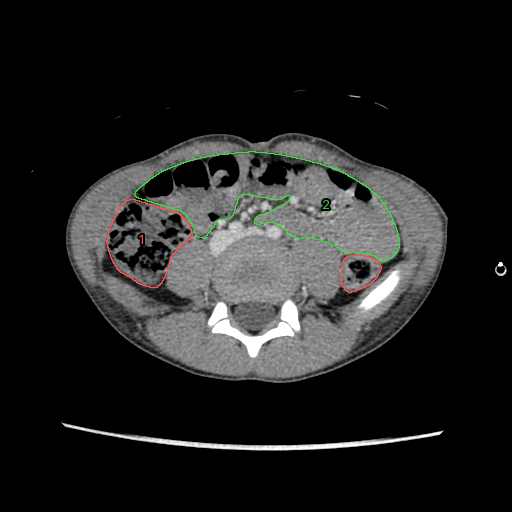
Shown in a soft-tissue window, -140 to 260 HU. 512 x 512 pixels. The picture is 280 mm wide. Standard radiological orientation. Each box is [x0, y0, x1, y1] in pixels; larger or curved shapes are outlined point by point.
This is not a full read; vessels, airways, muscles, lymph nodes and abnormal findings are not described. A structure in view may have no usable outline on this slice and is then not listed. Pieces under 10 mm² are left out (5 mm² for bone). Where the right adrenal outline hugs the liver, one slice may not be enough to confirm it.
Transverse CT slice, 7-year-old male, contrast-enhanced.
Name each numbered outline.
1: large intestine
2: small intestine
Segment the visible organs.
Small intestine: outline 248,151 317,162 339,170 368,187 384,203 393,219 399,237 397,252 380,261 366,253 344,252 312,237 296,238 273,222 254,223 256,216 285,203 289,195 276,200 241,195 233,215 219,219 204,238 195,235 192,224 181,211 134,195 150,178 177,164 210,155; 47.5 cm²
Large intestine: outline 129,199 179,213 192,232 191,238 172,255 166,274 157,287 137,283 120,272 108,251 106,240 112,220 119,207; [341, 255, 381, 292]; 19.0 cm²
Bones: outline 287,301 290,301 297,310 299,329 295,330 292,336 278,336 265,341 260,346 254,357 248,353 246,346 240,340 227,334 213,332 213,327 208,323 216,305 218,303 222,303 225,305 227,313 224,318 229,321 232,327 244,335 263,335 267,331 275,328 283,320 280,317 281,310 282,306; outline 394,271 396,273 395,275 397,281 392,290 384,298 370,308 366,308 363,306 362,302 369,293
Skin surface: outline 287,133 322,138 362,160 403,174 438,202 447,221 445,256 431,291 415,314 388,341 363,357 333,371 293,382 203,377 166,363 129,342 94,305 70,263 66,227 77,200 93,183 113,170 149,158 191,138 228,134 258,141